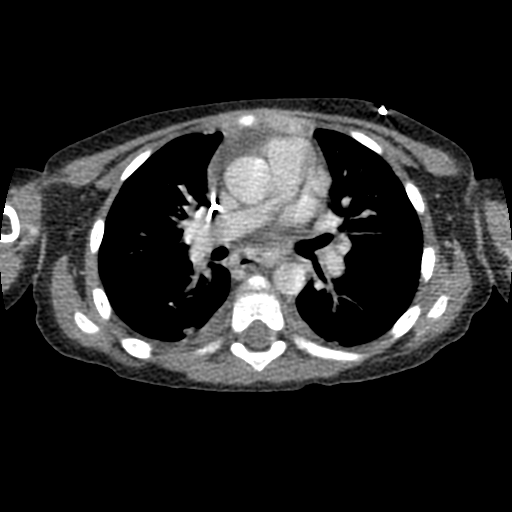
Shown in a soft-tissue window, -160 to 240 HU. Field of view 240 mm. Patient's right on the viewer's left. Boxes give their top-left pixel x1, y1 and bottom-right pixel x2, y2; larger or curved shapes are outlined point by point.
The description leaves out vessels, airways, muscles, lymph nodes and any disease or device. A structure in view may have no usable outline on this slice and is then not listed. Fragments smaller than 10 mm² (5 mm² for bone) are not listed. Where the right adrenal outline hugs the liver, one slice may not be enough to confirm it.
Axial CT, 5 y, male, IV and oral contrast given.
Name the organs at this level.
Right lung, heart, esophagus, vertebral canal and left lung.
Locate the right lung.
Outline [217, 133, 219, 142, 205, 167, 203, 199, 198, 201, 184, 183, 178, 183, 177, 188, 185, 202, 176, 207, 177, 214, 170, 218, 173, 226, 181, 231, 178, 242, 184, 246, 186, 259, 191, 265, 187, 276, 189, 280, 181, 291, 184, 296, 191, 298, 200, 282, 207, 286, 214, 280, 213, 266, 220, 266, 227, 272, 227, 293, 201, 325, 183, 327, 178, 339, 151, 337, 128, 324, 108, 297, 99, 263, 106, 220, 124, 183, 156, 152, 182, 136]; area 34.9 cm².
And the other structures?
Heart: outline [266, 131, 298, 134, 316, 144, 329, 176, 323, 213, 313, 227, 293, 239, 249, 247, 227, 245, 214, 231, 206, 208, 205, 184, 210, 162, 226, 141]; area 26.4 cm²
Esophagus: x1=235 y1=252 x2=261 y2=269
Vertebral canal: x1=244 y1=321 x2=270 y2=348
Left lung: outline [319, 129, 345, 134, 380, 156, 401, 182, 422, 232, 418, 284, 409, 305, 384, 333, 351, 346, 316, 333, 296, 306, 296, 298, 308, 284, 319, 290, 333, 286, 344, 273, 344, 258, 352, 245, 340, 229, 343, 218, 330, 202, 332, 178, 315, 137]; area 35.5 cm²
Bone: x1=1 y1=205 x2=20 y2=242; x1=75 y1=312 x2=97 y2=332; x1=90 y1=220 x2=103 y2=252; x1=93 y1=288 x2=110 y2=318; outline [146, 151, 149, 152, 147, 157, 129, 175, 122, 179, 121, 176, 124, 170, 133, 160]; x1=122 y1=338 x2=150 y2=357; x1=203 y1=344 x2=217 y2=353; outline [276, 341, 282, 341, 285, 344, 283, 351, 268, 362, 260, 370, 256, 369, 250, 363, 236, 355, 231, 349, 231, 346, 233, 344, 240, 343, 248, 352, 251, 353, 267, 352, 271, 348, 272, 344]; x1=232 y1=293 x2=283 y2=331; x1=242 y1=116 x2=251 y2=125; x1=248 y1=276 x2=265 y2=288; outline [297, 340, 310, 342, 312, 344, 329, 350, 354, 354, 357, 355, 357, 357, 355, 359, 349, 360, 322, 357, 311, 353, 305, 347, 301, 347, 296, 341]; x1=352 y1=132 x2=381 y2=152; x1=392 y1=306 x2=419 y2=337; x1=406 y1=183 x2=424 y2=211; x1=422 y1=248 x2=435 y2=279; x1=428 y1=296 x2=447 y2=317
Body surface (skin): outline [298, 97, 352, 98, 400, 112, 455, 143, 474, 167, 500, 188, 510, 208, 510, 291, 491, 299, 457, 339, 429, 359, 383, 377, 287, 391, 223, 392, 161, 386, 129, 379, 61, 353, 44, 337, 34, 311, 26, 301, 1, 295, 1, 207, 20, 172, 43, 163, 74, 142, 139, 116, 216, 102]